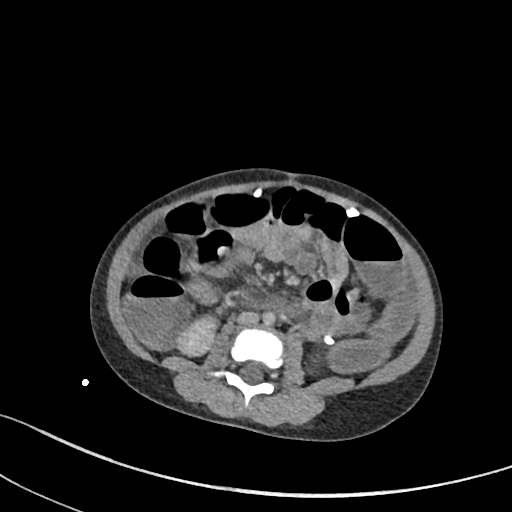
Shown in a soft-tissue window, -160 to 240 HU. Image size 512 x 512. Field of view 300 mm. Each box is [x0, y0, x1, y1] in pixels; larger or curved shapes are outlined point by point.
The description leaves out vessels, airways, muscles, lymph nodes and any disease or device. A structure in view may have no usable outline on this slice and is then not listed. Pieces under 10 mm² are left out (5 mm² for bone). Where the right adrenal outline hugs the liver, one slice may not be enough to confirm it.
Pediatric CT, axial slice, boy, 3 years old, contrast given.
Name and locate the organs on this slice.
Large intestine at outline 232,190 244,190 268,198 271,203 269,213 243,227 216,224 187,240 183,266 187,277 185,290 193,315 175,336 171,350 157,352 147,348 134,337 120,309 120,299 128,288 128,266 170,208 187,200; outline 355,213 376,219 400,242 417,293 417,311 409,333 393,347 383,364 368,371 340,374 327,366 325,357 328,350 340,340 366,336 369,326 381,315 386,304 366,288 344,249 344,225. Right kidney at outline 205,315 212,315 216,317 219,321 211,346 205,353 198,356 190,356 184,354 179,350 176,344 177,338 188,326. Small intestine: outline 286,185 323,194 342,204 347,212 341,228 341,245 372,311 369,321 357,335 307,340 283,312 219,305 202,307 187,291 185,255 189,240 216,226 240,229 260,222 272,210 272,193. The bones are at outline 226,373 231,373 238,376 248,385 254,386 262,383 267,383 270,384 273,389 269,393 254,394 247,400 243,392 238,387 228,382 225,375; outline 245,330 260,330 268,332 278,339 281,344 281,352 279,356 280,363 278,366 271,367 257,359 245,359 238,361 233,357 232,349 236,339. Skin surface: outline 243,168 310,174 347,184 390,212 427,255 439,284 443,307 439,353 421,396 386,426 352,439 307,441 214,423 175,411 141,395 116,374 102,355 92,331 90,292 100,258 117,231 140,209 161,196 200,178.